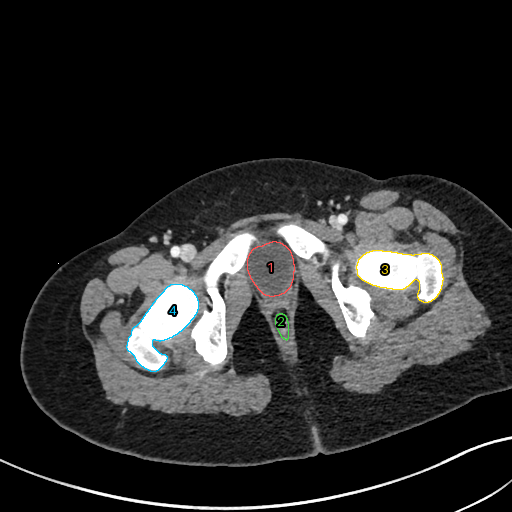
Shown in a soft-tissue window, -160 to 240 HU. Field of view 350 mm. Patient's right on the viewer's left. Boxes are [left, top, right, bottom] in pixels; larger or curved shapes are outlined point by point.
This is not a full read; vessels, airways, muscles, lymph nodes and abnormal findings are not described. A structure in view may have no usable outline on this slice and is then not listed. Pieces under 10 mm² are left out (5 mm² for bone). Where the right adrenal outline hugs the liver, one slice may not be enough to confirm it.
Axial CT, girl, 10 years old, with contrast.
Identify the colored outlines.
1: urinary bladder
2: rectum
3: left proximal femur
4: right proximal femur
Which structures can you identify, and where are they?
Urinary bladder: outline 272,241 280,242 290,250 293,258 294,271 290,287 284,293 269,296 263,294 250,278 247,270 247,258 253,248
Rectum: outline 279,313 284,314 287,318 288,338 286,340 281,337 275,324 276,315
Right proximal femur: outline 170,284 182,284 191,289 197,297 198,309 190,322 177,334 164,340 154,339 152,341 152,345 160,353 165,354 167,359 158,370 150,371 136,361 127,350 126,345 132,328
Left proximal femur: outline 372,250 412,255 429,253 435,256 441,264 443,277 441,289 437,296 428,302 419,300 417,297 419,282 416,279 403,289 379,287 362,280 357,275 357,262 363,254
Other bones: outline 242,234 249,234 254,238 250,241 242,266 232,274 226,271 222,272 215,282 217,292 225,306 227,352 222,361 212,364 206,361 197,351 191,333 204,311 211,312 213,308 212,298 207,291 208,286 205,280 211,264 231,240; outline 289,225 295,225 316,237 323,244 325,250 316,251 308,258 304,258 298,255 292,249 284,236 278,231 282,227; outline 335,265 337,265 337,277 345,288 348,288 351,285 358,287 364,290 370,298 369,304 373,316 370,319 370,323 363,337 355,336 348,329 344,315 332,289 331,281 333,267
Skin surface: outline 266,158 313,160 356,170 374,178 410,174 442,178 474,194 509,224 511,388 480,397 427,423 360,449 244,469 203,469 150,463 93,445 52,420 29,394 20,363 26,319 47,280 72,257 116,235 150,206 186,182 218,168